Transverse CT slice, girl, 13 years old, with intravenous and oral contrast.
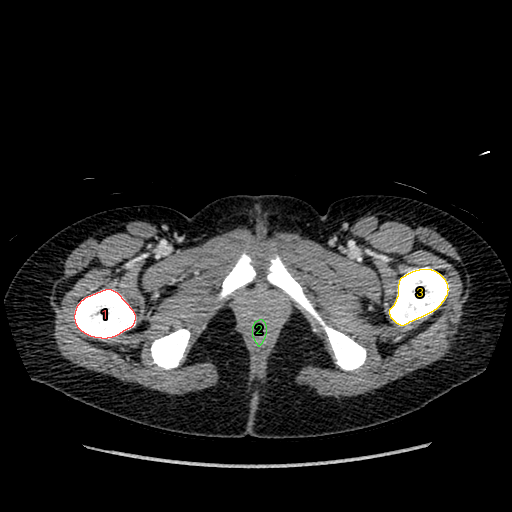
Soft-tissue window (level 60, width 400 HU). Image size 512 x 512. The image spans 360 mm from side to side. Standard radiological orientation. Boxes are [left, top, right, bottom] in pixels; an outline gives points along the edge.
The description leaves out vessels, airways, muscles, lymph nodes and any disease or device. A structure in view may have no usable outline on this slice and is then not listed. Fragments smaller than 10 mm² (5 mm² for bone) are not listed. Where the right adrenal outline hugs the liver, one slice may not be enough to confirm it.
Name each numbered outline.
1: right proximal femur
2: rectum
3: left proximal femur
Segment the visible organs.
Rectum at [252, 319, 266, 346]. The right proximal femur is at [74, 289, 135, 338]. The left proximal femur is at [389, 269, 448, 325]. Other bones at [151, 329, 190, 369]; outline 244,254 249,257 249,264 253,268 255,275 247,283 223,295 223,281; outline 276,258 280,260 287,272 299,284 302,289 301,290 303,295 311,305 314,313 308,311 287,292 273,284 267,278 270,272 270,266 272,264 271,261; outline 327,327 334,329 347,336 365,350 365,359 361,365 355,369 347,370 343,369 337,363 337,359 325,329. The outer skin contour is at outline 266,194 291,196 319,210 351,196 403,196 444,210 469,225 493,249 510,275 510,295 495,344 483,369 469,381 402,417 346,433 290,440 173,433 91,407 33,378 16,344 4,298 20,267 48,239 83,218 114,208 149,204 192,214 227,196.